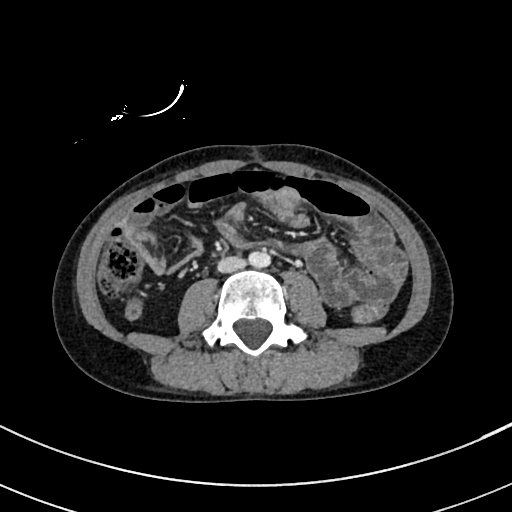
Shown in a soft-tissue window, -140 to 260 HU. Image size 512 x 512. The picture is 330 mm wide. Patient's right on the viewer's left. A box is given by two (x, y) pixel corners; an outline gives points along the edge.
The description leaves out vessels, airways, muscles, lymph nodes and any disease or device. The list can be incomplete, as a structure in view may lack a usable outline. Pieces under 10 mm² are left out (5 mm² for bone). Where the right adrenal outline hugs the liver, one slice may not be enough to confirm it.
Axial CT image, boy aged 5, contrast given.
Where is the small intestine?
Outline (240, 169) (327, 179) (368, 201) (390, 225) (395, 243) (407, 257) (407, 272) (395, 298) (389, 301) (358, 300) (342, 307) (331, 306) (324, 300) (302, 258) (269, 245) (247, 248) (231, 245) (213, 221) (242, 201) (245, 203) (243, 219) (228, 223) (249, 242) (270, 237) (300, 243) (323, 234) (340, 248) (337, 259) (343, 268) (350, 268) (356, 263) (345, 236) (351, 228) (345, 222) (322, 215) (302, 201) (296, 212) (304, 212) (310, 224) (292, 227) (243, 192) (208, 201) (198, 208) (188, 207) (183, 199) (166, 213) (156, 215) (147, 229) (156, 234) (157, 247) (148, 241) (142, 243) (152, 258) (162, 254) (166, 267) (171, 267) (195, 249) (187, 240) (189, 234) (201, 240) (204, 250) (175, 272) (158, 275) (129, 242) (118, 222) (134, 204) (158, 188); 70.9 cm².
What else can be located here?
Large intestine: outline (116, 226) (122, 229) (127, 242) (142, 258) (143, 269) (141, 278) (137, 284) (125, 289) (117, 298) (113, 298) (102, 291) (98, 282) (98, 268) (108, 234); outline (133, 296) (138, 297) (142, 301) (143, 311) (140, 316) (130, 321) (125, 316) (125, 307) (127, 301); outline (372, 303) (389, 304) (387, 311) (381, 318) (373, 320) (368, 323) (358, 323) (350, 317) (350, 310) (354, 306); 13.5 cm²
Bones: outline (243, 272) (265, 274) (278, 283) (285, 304) (283, 322) (287, 326) (298, 327) (305, 334) (304, 339) (296, 343) (288, 338) (285, 346) (270, 344) (257, 355) (245, 352) (232, 342) (221, 345) (219, 337) (211, 345) (208, 343) (203, 332) (218, 317) (224, 283) (234, 274) with a hole (256, 316) (270, 321) (273, 329) (257, 350) (250, 350) (236, 335) (232, 324) (240, 317)
Skin surface: outline (219, 144) (299, 144) (331, 152) (376, 178) (417, 213) (443, 252) (453, 288) (453, 308) (447, 333) (425, 364) (395, 383) (351, 395) (297, 401) (190, 403) (148, 399) (117, 391) (90, 377) (71, 359) (54, 323) (52, 292) (58, 264) (77, 227) (102, 200) (136, 174) (180, 152)